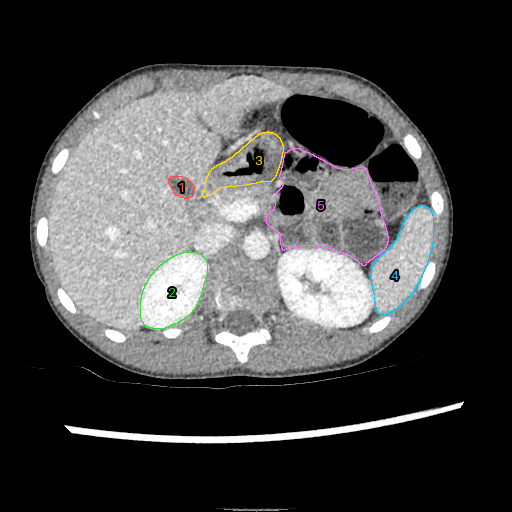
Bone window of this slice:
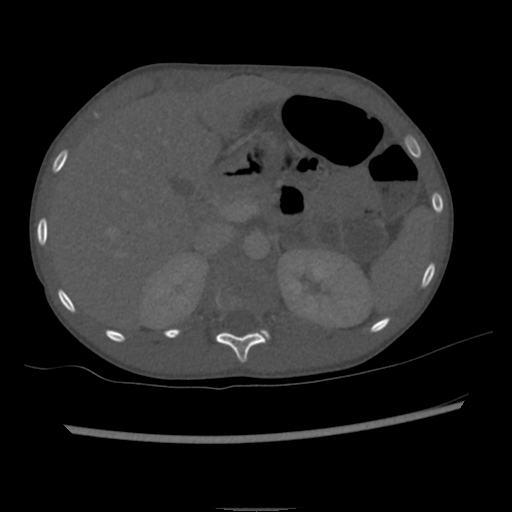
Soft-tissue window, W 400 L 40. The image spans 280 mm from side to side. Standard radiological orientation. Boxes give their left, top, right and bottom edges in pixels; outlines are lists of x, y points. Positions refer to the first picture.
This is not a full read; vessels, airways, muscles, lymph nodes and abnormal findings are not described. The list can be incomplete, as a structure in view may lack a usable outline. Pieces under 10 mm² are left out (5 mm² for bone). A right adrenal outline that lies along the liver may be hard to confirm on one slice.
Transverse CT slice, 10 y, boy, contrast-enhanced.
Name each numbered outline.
1: gallbladder
2: right kidney
3: stomach
4: spleen
5: small intestine
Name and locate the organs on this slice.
- Liver: outline (244, 75) (266, 78) (286, 87) (291, 93) (280, 99) (258, 103) (242, 114) (235, 129) (220, 138) (221, 145) (204, 176) (201, 190) (198, 191) (186, 175) (172, 173) (167, 176) (167, 185) (173, 195) (189, 201) (193, 236) (187, 248) (163, 259) (147, 275) (137, 301) (139, 326) (123, 329) (91, 317) (75, 303) (60, 279) (49, 236) (54, 193) (74, 150) (98, 123) (132, 102) (155, 94) (198, 90)
- Right kidney: outline (182, 252) (195, 252) (206, 259) (207, 274) (199, 300) (192, 312) (177, 323) (165, 328) (148, 327) (140, 318) (140, 298) (144, 285) (160, 264)
- Gallbladder: left=168, top=176, right=194, bottom=198
- Pancreas: outline (257, 184) (266, 184) (271, 188) (273, 193) (273, 206) (271, 209) (260, 205) (252, 199) (243, 198) (227, 205) (220, 210) (213, 219) (199, 226) (195, 226) (192, 211) (208, 198) (224, 188) (238, 188)
- Stomach: outline (267, 131) (276, 134) (283, 145) (281, 161) (275, 177) (271, 181) (221, 187) (210, 195) (203, 197) (201, 193) (211, 168) (231, 157) (258, 134)
- Spinal canal: left=225, top=310, right=256, bottom=336
- Large intestine: left=239, top=107, right=262, bottom=128; outline (296, 93) (342, 99) (368, 110) (384, 125) (381, 146) (385, 148) (397, 142) (406, 149) (419, 169) (420, 185) (415, 202) (400, 219) (390, 224) (385, 221) (378, 192) (364, 165) (335, 165) (302, 146) (284, 129) (279, 117) (280, 107)
- Small intestine: outline (293, 148) (309, 152) (338, 168) (363, 166) (366, 169) (378, 199) (388, 241) (385, 249) (365, 265) (345, 253) (321, 246) (302, 245) (282, 250) (280, 234) (266, 223) (266, 216) (274, 208) (276, 192) (283, 184) (279, 174) (284, 153)
- Left kidney: outline (295, 248) (329, 250) (356, 262) (371, 287) (372, 303) (367, 317) (354, 325) (329, 327) (295, 315) (288, 308) (277, 281) (279, 258)
- Spleen: outline (420, 205) (427, 206) (433, 215) (433, 242) (429, 259) (410, 296) (392, 312) (378, 313) (370, 279) (372, 265) (392, 245) (406, 216)
- Skeleton: left=36, top=218, right=48, bottom=245; left=52, top=149, right=68, bottom=173; left=57, top=288, right=76, bottom=312; left=105, top=329, right=125, bottom=342; left=163, top=328, right=180, bottom=338; outline (261, 329) (267, 330) (270, 336) (269, 339) (267, 339) (265, 343) (256, 344) (252, 346) (249, 349) (247, 359) (244, 362) (241, 362) (237, 358) (234, 351) (229, 346) (221, 344) (215, 339) (216, 335) (223, 331) (227, 331) (237, 336) (243, 336) (247, 333) (259, 331); left=369, top=317, right=390, bottom=332; left=404, top=135, right=421, bottom=158; left=420, top=262, right=435, bottom=287; left=431, top=192, right=443, bottom=213
- Outer skin contour: outline (163, 63) (309, 66) (343, 70) (378, 86) (422, 133) (449, 189) (452, 208) (449, 255) (439, 284) (424, 310) (380, 352) (347, 369) (302, 377) (158, 379) (132, 373) (107, 361) (84, 345) (60, 321) (36, 272) (30, 244) (32, 198) (43, 160) (61, 130) (100, 90) (132, 70)